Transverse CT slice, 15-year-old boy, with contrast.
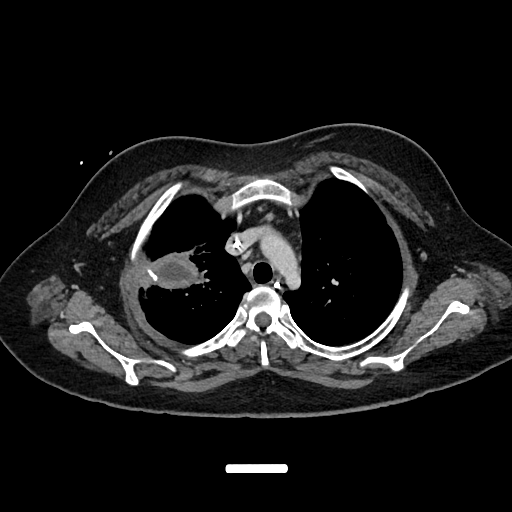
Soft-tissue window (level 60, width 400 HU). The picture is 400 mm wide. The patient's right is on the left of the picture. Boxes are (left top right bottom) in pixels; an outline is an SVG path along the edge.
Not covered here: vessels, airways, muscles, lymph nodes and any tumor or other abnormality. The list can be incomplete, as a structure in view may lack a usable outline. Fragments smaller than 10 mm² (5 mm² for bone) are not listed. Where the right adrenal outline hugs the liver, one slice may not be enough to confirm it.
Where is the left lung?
Outline M327 180L348 182L372 201L393 234L401 259V285L389 312L362 337L337 345H327L308 336L294 320L284 298L286 292L298 290L302 284L304 240L300 213L318 187Z with a hole M333 277L340 282L337 286L330 282Z.
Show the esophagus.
At (270 278 283 290).
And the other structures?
Spinal canal: outline M259 313H266L269 315L270 322L268 325L259 326L256 323L254 318Z
Right lung: outline M186 196L202 198L222 221L230 220L235 224L223 249L235 260L250 286L239 298L230 320L213 336L196 343L173 339L158 330L146 318L144 308L152 288L170 292L180 290L187 296L192 287L204 288L210 281L205 275L208 270L201 269L193 260L195 256L210 253L202 248L205 241L155 258L148 250L154 225L169 206Z
Bones: outline M83 321H87L92 325L99 338L109 348L126 358L139 360L132 366L133 372L137 378L136 384H131L126 381V371L122 363L109 352L94 335L88 331H81L74 334L69 330V327L71 325L78 324Z; outline M177 184H179L178 189L173 194L165 208L151 224L132 257V250L136 238L148 215L163 194L171 187Z; (155 360 174 370); outline M258 287H267L275 292L280 306L285 305L288 308L292 320L308 338L318 344L335 348L350 346L369 336L387 319L406 290L407 297L396 322L379 341L360 353L339 360L307 351L298 345L290 347L275 331L268 333L266 329L272 320L264 310L254 316V323L259 329L257 331L246 326L247 316L244 318L241 313L239 314L236 320L241 323L234 331L243 330L245 333L234 345L225 343L221 347L195 356L184 352L218 334L234 318L240 307L245 305L244 309L248 313L253 307L269 302L271 298L267 292H260L250 300L247 299V295Z; outline M266 179L284 187L289 192L290 203L273 198L264 197L253 199L237 207H232L234 195L240 189L256 180Z; (261 342 267 365); outline M332 168H340L347 172L354 177L365 189L364 190L352 181L337 177L333 173L331 169Z; outline M453 301H458L465 304L469 308V311L465 314H462L457 311L450 312L441 321L438 327L433 332L422 338L414 347L407 352L403 357V366L400 369L394 370L387 364L381 362H370L361 365V363L369 357H391L407 350L414 342H416L426 334L440 320L448 306Z
Skin surface: outline M343 123L379 126L418 144L437 164L465 211L482 227L511 245L509 361L416 399L364 411L279 419L193 417L132 411L88 401L39 379L1 344V273L63 217L89 180L115 154L140 142L166 136L253 144Z